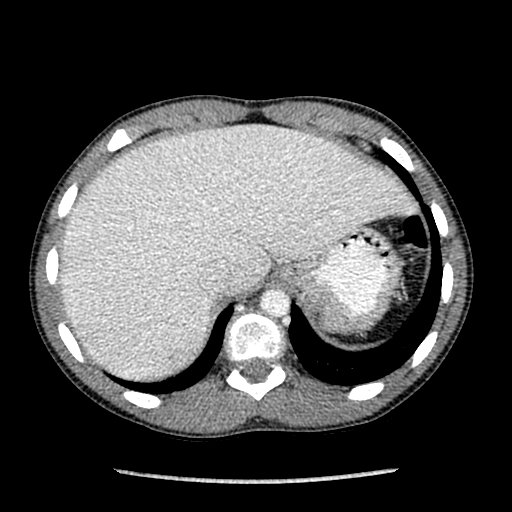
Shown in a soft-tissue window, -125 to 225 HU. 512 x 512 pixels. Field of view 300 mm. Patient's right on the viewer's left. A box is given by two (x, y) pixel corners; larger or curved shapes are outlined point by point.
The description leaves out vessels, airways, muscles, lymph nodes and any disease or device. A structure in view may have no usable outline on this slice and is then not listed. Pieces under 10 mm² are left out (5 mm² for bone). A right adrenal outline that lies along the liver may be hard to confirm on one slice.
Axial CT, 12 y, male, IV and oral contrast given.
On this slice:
| Organ or tissue | Where |
|---|---|
| Vertebral canal | (242, 359)-(267, 380) |
| Right lung | outline (227, 310) (229, 310) (230, 313) (223, 328) (223, 335) (219, 349) (209, 368) (196, 381) (180, 389) (173, 389) (170, 391) (146, 391) (138, 387) (140, 385) (147, 384) (160, 384) (162, 382) (172, 380) (187, 372) (202, 355) (210, 341) (218, 318) (223, 312) |
| Left lung | outline (426, 210) (430, 212) (437, 232) (441, 282) (435, 313) (423, 338) (403, 362) (374, 379) (358, 383) (334, 383) (311, 373) (300, 360) (290, 338) (292, 309) (295, 307) (301, 313) (322, 342) (336, 350) (357, 354) (387, 344) (414, 315) (426, 292) (433, 267) (432, 232); outline (385, 154) (392, 158) (409, 175) (414, 186) (413, 190) (384, 159) (383, 155) |
| Liver | outline (243, 124) (298, 130) (336, 144) (389, 173) (409, 195) (413, 212) (361, 223) (307, 257) (274, 261) (259, 287) (248, 295) (220, 296) (211, 308) (203, 345) (179, 371) (154, 380) (127, 379) (108, 371) (93, 360) (80, 343) (62, 300) (62, 251) (68, 219) (77, 197) (98, 173) (134, 148) (179, 134) |
| Stomach | outline (366, 225) (380, 232) (399, 256) (399, 284) (386, 311) (372, 326) (356, 333) (334, 332) (319, 322) (293, 285) (272, 279) (270, 272) (274, 266) (292, 264) (318, 254) |
| Large bowel | (400, 215)-(428, 249) |
| Bone | (46, 250)-(57, 281); outline (71, 187) (74, 187) (76, 189) (75, 198) (69, 210) (65, 214) (60, 214) (58, 211) (58, 206) (65, 193); outline (61, 325) (65, 326) (69, 330) (77, 343) (81, 355) (79, 359) (76, 358) (70, 352) (62, 340) (59, 332) (59, 327); (108, 130)-(129, 149); (126, 392)-(158, 407); outline (275, 368) (280, 368) (283, 371) (283, 380) (259, 398) (253, 397) (245, 391) (233, 387) (228, 382) (229, 376) (233, 372) (237, 372) (250, 384) (259, 384) (264, 382); (231, 315)-(279, 358); (350, 384)-(381, 399); outline (384, 139) (395, 142) (406, 152) (411, 161) (412, 165) (410, 168) (406, 168) (402, 165) (383, 147) (382, 141); outline (431, 334) (435, 335) (435, 341) (432, 347) (420, 362) (416, 364) (414, 363) (414, 355) (416, 350) (421, 343); (432, 206)-(447, 233); (442, 266)-(453, 298) |
| Body surface (skin) | outline (196, 94) (252, 100) (325, 96) (363, 104) (398, 125) (446, 186) (465, 227) (471, 249) (473, 287) (469, 309) (453, 345) (435, 372) (409, 398) (384, 416) (353, 429) (318, 435) (260, 432) (215, 441) (175, 439) (117, 417) (97, 405) (69, 380) (48, 352) (32, 314) (29, 268) (38, 222) (53, 188) (82, 150) (121, 115) (159, 100) |